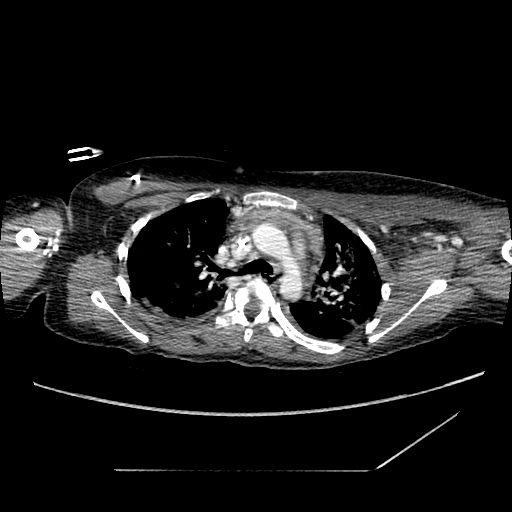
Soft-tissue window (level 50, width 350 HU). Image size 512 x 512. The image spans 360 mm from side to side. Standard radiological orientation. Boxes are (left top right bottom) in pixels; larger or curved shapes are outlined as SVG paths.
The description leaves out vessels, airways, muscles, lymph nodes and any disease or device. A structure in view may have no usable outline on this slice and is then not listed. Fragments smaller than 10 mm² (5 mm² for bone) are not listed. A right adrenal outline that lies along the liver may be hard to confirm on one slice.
Axial CT image, 15-year-old female, with intravenous contrast.
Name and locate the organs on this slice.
Right lung at outline M206 198L223 200L228 212L224 239L209 257L210 264L203 267L200 277L209 276L211 284L225 289L211 309L193 316L176 317L133 291L127 269L128 252L148 222L177 206Z. Thymus at outline M258 209L280 210L316 225L319 228L322 237L321 247L319 251L316 254L312 252L310 249L307 234L302 229L294 225L265 219L252 223L241 229L233 226V223L238 218Z. Spinal canal: (244 303 259 316). Esophagus at (260 271 277 286). Left lung at outline M326 216L337 220L360 239L369 251L381 281L380 296L374 312L361 322H353V328L339 337H320L307 332L291 311L293 305L302 302L320 300L328 305L344 298L343 293L329 282L331 278L345 272L343 266L339 263L332 271L321 270L325 257Z. The bones are at (15 228 39 250); outline M95 291H98L102 295L106 303L117 316L108 310L99 307L92 301L91 296Z; (116 276 129 302); (118 243 127 257); outline M119 319L122 320L133 330L146 336L147 341L144 342L135 336Z; (131 216 149 232); (187 192 210 201); outline M240 288H247L248 290V300L244 304L243 308V314L248 324L242 325L238 322H230L227 325H222L217 323L216 319L218 317L220 318L232 312L236 308L234 300L235 295Z; (225 294 233 309); (244 192 296 209); (244 329 251 340); outline M257 278L268 287L273 300L279 304L284 317L297 331L308 338L333 343L342 346V348L334 353H323L298 343L289 337L283 330L280 335H274L269 329V326H276L282 331L283 328L273 316L269 308L267 310L268 320L266 322L255 323L254 321L262 309L263 302L256 294L255 289L248 285V283Z; (358 230 375 251); (366 319 379 333); outline M388 328L390 329L375 341H369L371 336L378 334Z; (382 284 390 299); (392 314 407 326); outline M435 280H445V289L442 292L428 296L421 301L414 309L410 311L421 299L427 289Z; (501 240 510 263). The skin surface is at outline M149 156H197L262 170L379 172L448 184L495 198L502 202L510 216L511 282L503 315L496 322L461 327L438 339L384 357L331 369L309 370L263 369L227 361L195 363L78 343L52 331L38 303L20 315H11L2 299L0 282L1 216L6 205L24 194L66 196L83 179L103 168Z.